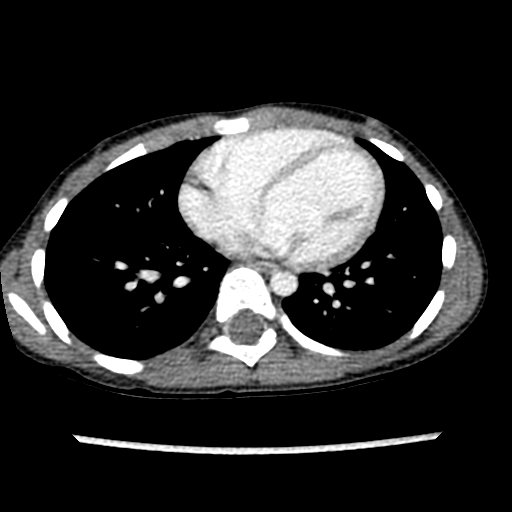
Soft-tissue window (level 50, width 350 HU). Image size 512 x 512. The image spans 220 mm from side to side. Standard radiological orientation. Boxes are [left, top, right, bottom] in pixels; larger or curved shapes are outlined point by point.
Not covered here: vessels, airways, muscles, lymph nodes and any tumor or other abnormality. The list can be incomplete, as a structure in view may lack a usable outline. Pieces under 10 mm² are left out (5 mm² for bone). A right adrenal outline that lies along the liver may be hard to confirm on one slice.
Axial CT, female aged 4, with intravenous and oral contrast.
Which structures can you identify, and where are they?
Right lung: outline 183,142 194,142 199,148 181,177 176,194 177,212 189,232 224,262 213,302 195,329 174,345 135,357 108,353 77,335 50,296 45,269 52,232 71,202 99,178 123,164 with a hole 114,258 135,267 158,269 167,277 191,275 194,281 175,292 162,306 157,306 152,295 162,282 149,286 141,284 132,292 125,292 122,285 126,275 112,268; about 44.8 cm² on this slice. Heart at outline 294,127 339,135 365,151 378,165 383,181 381,199 373,224 362,242 338,261 299,267 273,258 230,255 195,235 182,218 180,191 201,155 212,145 231,136; about 41.5 cm² on this slice. The spinal canal is at outline 242,309 252,310 259,316 261,320 262,327 260,335 255,341 250,343 243,343 237,341 232,336 229,330 229,323 231,318. Esophagus at [252, 259, 274, 274]. Left lung: outline 371,146 403,164 421,185 440,229 440,272 431,298 406,330 382,345 352,348 329,344 307,335 294,324 283,304 302,287 312,286 319,291 319,296 313,300 316,304 337,310 343,305 339,289 350,289 358,283 352,276 352,268 377,230 387,194 384,171 369,149; about 26.3 cm² on this slice. The skeleton is at outline 11,293 15,294 25,302 44,327 45,331 43,333 40,333 17,312 9,299 9,294; [31, 250, 44, 286]; [43, 302, 69, 342]; [44, 199, 66, 230]; outline 99,354 119,359 132,360 140,364 141,368 133,373 121,373 113,371 101,365 95,359 95,356; outline 138,144 143,145 145,150 143,154 108,168 114,160; outline 268,329 274,331 275,342 252,365 248,365 241,359 223,351 214,349 210,346 216,338 221,336 227,337 232,343 236,345 255,346 259,342 263,333; [217, 118, 247, 135]; outline 242,267 255,271 261,277 263,284 268,289 270,302 275,311 274,315 270,318 262,313 255,312 249,307 243,307 226,320 219,321 217,318 217,306 222,282 227,274; outline 284,315 289,322 304,336 315,342 331,348 340,354 325,354 303,346 283,326 281,318; [371, 138, 403, 160]; outline 439,291 443,292 443,300 437,313 424,329 416,336 411,337 415,324 423,314 434,296; [426, 185, 441, 209]; [442, 236, 456, 267]. Outer skin contour: outline 270,102 326,104 365,114 399,132 431,162 467,212 487,263 485,297 467,328 440,351 408,367 344,385 297,393 169,397 107,387 29,357 18,345 1,305 0,248 1,242 16,229 52,181 99,142 138,124 172,115.